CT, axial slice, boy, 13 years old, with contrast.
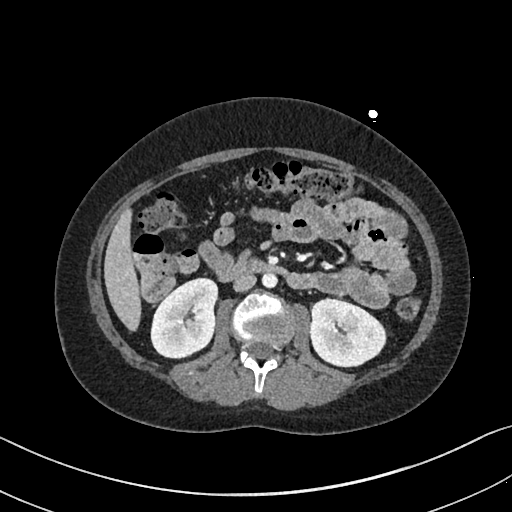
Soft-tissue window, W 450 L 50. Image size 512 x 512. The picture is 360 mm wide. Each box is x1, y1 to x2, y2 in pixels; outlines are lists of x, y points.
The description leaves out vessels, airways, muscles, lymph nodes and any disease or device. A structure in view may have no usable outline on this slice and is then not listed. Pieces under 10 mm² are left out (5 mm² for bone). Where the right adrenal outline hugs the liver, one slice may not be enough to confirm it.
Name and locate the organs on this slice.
Liver at outline [128, 210, 130, 211, 129, 248, 140, 301, 139, 320, 134, 330, 125, 326, 117, 315, 110, 301, 105, 282, 105, 259, 108, 244, 118, 220]; area 13.7 cm². Duodenum: outline [251, 256, 255, 256, 264, 262, 283, 268, 289, 274, 285, 277, 269, 271, 248, 271, 247, 264]; area 2.2 cm². Small bowel at outline [352, 197, 373, 200, 401, 214, 408, 222, 408, 266, 416, 275, 415, 286, 404, 295, 389, 293, 390, 302, 385, 307, 367, 307, 347, 294, 326, 293, 316, 287, 295, 289, 287, 282, 293, 272, 318, 270, 337, 273, 349, 264, 353, 253, 340, 238, 317, 237, 306, 243, 282, 240, 261, 250, 260, 244, 271, 236, 271, 224, 239, 216, 230, 224, 235, 238, 220, 249, 228, 252, 234, 260, 244, 249, 248, 249, 250, 254, 241, 274, 228, 281, 218, 279, 198, 250, 202, 241, 213, 239, 214, 231, 221, 225, 220, 217, 227, 211, 249, 210, 255, 204, 288, 213, 297, 200, 313, 199, 323, 207]; area 61.4 cm². Large bowel at outline [163, 189, 176, 196, 177, 206, 187, 216, 187, 236, 184, 241, 177, 239, 174, 228, 167, 228, 159, 233, 164, 239, 165, 251, 174, 253, 182, 248, 192, 247, 197, 251, 199, 267, 192, 274, 178, 272, 173, 289, 159, 302, 149, 303, 140, 293, 141, 276, 131, 251, 139, 232, 135, 215, 149, 207, 156, 193]; outline [291, 158, 299, 160, 305, 166, 348, 173, 354, 177, 357, 185, 361, 181, 365, 184, 365, 193, 340, 200, 325, 201, 318, 200, 313, 195, 287, 199, 279, 191, 262, 192, 255, 187, 246, 188, 244, 174, 254, 165, 263, 164, 269, 167, 278, 160, 285, 162]; outline [411, 296, 418, 297, 421, 300, 421, 304, 417, 313, 413, 317, 410, 319, 405, 319, 396, 312, 395, 306, 399, 300]; area 42.1 cm². Right kidney: outline [197, 278, 209, 279, 217, 286, 217, 298, 213, 305, 213, 333, 207, 344, 195, 353, 180, 358, 166, 357, 152, 344, 154, 313, 178, 287]; area 20.1 cm². Left kidney at outline [323, 299, 347, 302, 371, 315, 385, 333, 385, 342, 380, 351, 354, 366, 335, 365, 322, 358, 313, 346, 310, 325, 312, 307]; area 19.5 cm². Bone: outline [252, 294, 275, 298, 280, 303, 281, 311, 275, 313, 267, 313, 245, 321, 242, 325, 242, 329, 251, 335, 247, 339, 244, 338, 235, 329, 234, 313, 238, 306, 248, 296]; outline [242, 352, 246, 352, 247, 355, 254, 360, 260, 368, 271, 359, 274, 359, 277, 363, 276, 367, 269, 370, 265, 375, 261, 391, 259, 392, 255, 389, 256, 380, 254, 372, 250, 368, 246, 367, 241, 359]. Body surface (skin) at outline [254, 96, 305, 100, 367, 124, 429, 177, 461, 229, 469, 263, 469, 308, 459, 352, 439, 386, 423, 402, 396, 419, 373, 427, 326, 435, 304, 435, 265, 427, 240, 427, 207, 433, 163, 429, 129, 419, 100, 403, 81, 385, 66, 360, 54, 308, 56, 266, 66, 229, 87, 192, 129, 148, 162, 124, 203, 106].